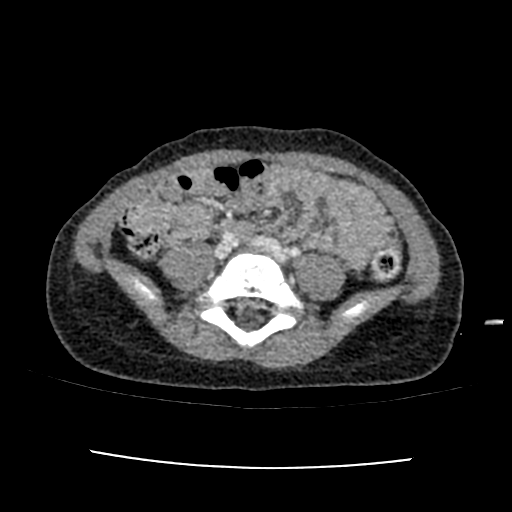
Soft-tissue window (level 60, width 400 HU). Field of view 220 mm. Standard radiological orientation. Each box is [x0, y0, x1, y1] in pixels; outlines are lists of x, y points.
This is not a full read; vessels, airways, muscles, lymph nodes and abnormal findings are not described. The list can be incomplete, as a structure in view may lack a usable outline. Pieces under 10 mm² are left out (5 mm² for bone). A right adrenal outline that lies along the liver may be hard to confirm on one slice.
Axial CT, 3-year-old male, with intravenous contrast.
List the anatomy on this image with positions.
- Large bowel: outline 145,193 156,195 161,200 163,209 161,246 157,255 149,260 137,258 127,248 124,236 117,222 122,207 131,199; outline 202,168 207,168 209,170 212,178 222,189 227,192 227,194 191,195 178,191 172,186 171,179 173,176 189,170; outline 250,158 262,159 265,162 265,171 261,177 248,183 240,175 237,166 239,163; outline 389,227 393,227 397,231 401,241 402,270 401,273 393,279 387,282 381,282 372,275 371,260 382,236
- Small bowel: outline 215,164 233,165 247,185 260,180 271,164 304,167 360,183 382,200 391,212 394,224 383,231 369,263 357,272 319,251 290,245 264,227 249,237 226,230 205,241 167,245 164,240 164,201 154,190 165,178 185,198 234,222 236,220 224,204 232,194 218,183 211,171
- Bone: [135, 280, 153, 298]; outline 244,253 263,255 273,260 278,265 283,280 301,305 280,307 263,297 244,295 221,300 217,304 227,317 245,332 259,330 279,313 294,318 295,323 291,327 279,329 252,346 240,344 225,330 203,319 201,313 214,303 212,301 208,304 198,299 208,292 229,261; [344, 302, 364, 316]
- Body surface (skin): outline 228,126 332,130 371,150 414,186 451,237 463,276 459,327 449,353 435,370 415,381 385,386 270,391 199,390 137,383 103,375 85,367 67,352 52,327 46,302 48,262 64,224 107,181 154,149 198,130